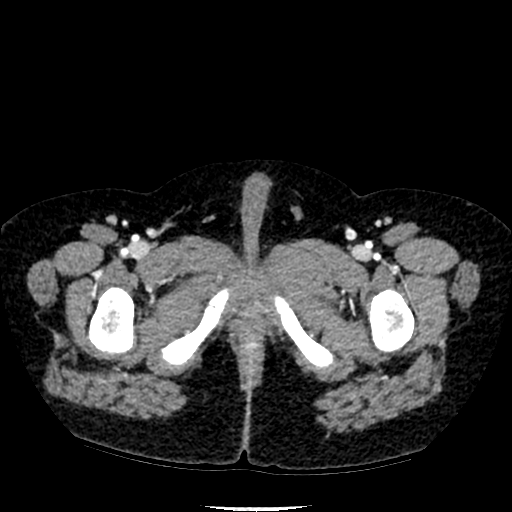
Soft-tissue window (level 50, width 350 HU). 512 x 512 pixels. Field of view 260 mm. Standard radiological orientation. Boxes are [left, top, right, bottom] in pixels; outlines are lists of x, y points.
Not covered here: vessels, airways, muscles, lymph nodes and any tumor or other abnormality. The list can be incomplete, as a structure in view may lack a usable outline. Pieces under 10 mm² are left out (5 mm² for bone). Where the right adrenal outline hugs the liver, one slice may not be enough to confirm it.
Axial CT image, 4 y, male, IV contrast given.
Anatomy:
Upper right femur: [89, 288, 133, 351]
Rectum: [244, 332, 257, 356]
Gonad: [291, 206, 302, 216]
Upper left femur: [370, 290, 413, 351]
Remaining bones: outline 222,290 227,291 228,297 217,323 200,342 191,356 184,362 180,364 172,364 167,361 163,357 162,350 173,341 192,332 199,325 211,299; outline 276,297 282,298 286,302 302,329 315,342 325,348 331,354 332,360 330,363 325,366 317,366 302,353 282,324 280,314 275,305
Body surface (skin): outline 247,159 277,159 304,164 363,192 414,188 450,194 481,206 510,227 510,300 489,358 460,408 417,451 377,463 316,470 287,470 250,463 201,465 160,461 82,439 64,424 38,389 22,358 1,300 1,224 24,208 55,196 99,188 148,190 199,166